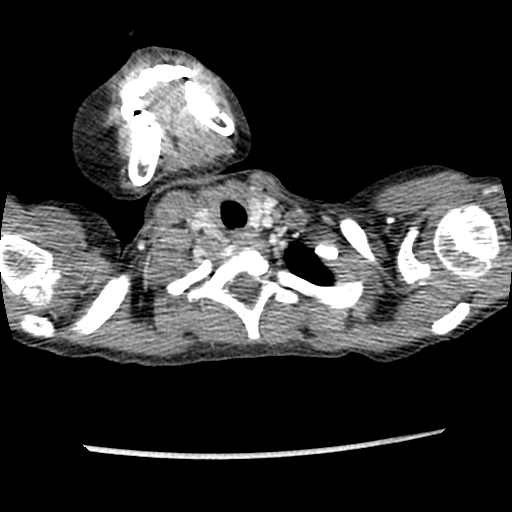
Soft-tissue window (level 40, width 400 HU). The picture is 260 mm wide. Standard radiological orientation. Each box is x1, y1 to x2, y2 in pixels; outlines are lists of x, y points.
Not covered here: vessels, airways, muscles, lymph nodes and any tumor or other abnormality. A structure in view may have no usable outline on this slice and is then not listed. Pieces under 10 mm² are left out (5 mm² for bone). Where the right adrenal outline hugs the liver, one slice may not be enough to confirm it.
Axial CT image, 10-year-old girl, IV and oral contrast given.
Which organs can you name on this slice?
Spinal canal, left lung and esophagus.
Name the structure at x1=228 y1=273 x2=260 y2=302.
Spinal canal.
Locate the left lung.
Outline [294, 243, 299, 243, 313, 252, 330, 275, 331, 280, 328, 284, 319, 285, 317, 283, 313, 283, 290, 270, 286, 263, 285, 255, 287, 249].
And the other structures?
Esophagus: x1=230 y1=228 x2=260 y2=244
Bones: outline [5, 234, 20, 235, 51, 256, 51, 267, 57, 272, 58, 277, 51, 285, 51, 295, 46, 301, 36, 304, 22, 293, 12, 292, 5, 282, 0, 269, 0, 244, 1, 238]; x1=22 y1=315 x2=52 y2=335; outline [119, 278, 123, 278, 125, 280, 126, 288, 117, 308, 94, 331, 89, 333, 82, 333, 78, 331, 76, 329, 76, 325, 88, 313, 104, 287, 110, 281]; outline [160, 64, 188, 68, 196, 89, 232, 121, 233, 130, 228, 135, 218, 133, 188, 109, 183, 90, 187, 81, 185, 77, 158, 83, 142, 98, 146, 102, 145, 109, 154, 115, 159, 126, 159, 154, 150, 178, 137, 185, 132, 181, 129, 172, 132, 129, 122, 112, 122, 106, 128, 85, 146, 69]; outline [205, 260, 208, 261, 211, 266, 211, 270, 205, 277, 190, 284, 182, 292, 178, 294, 170, 292, 169, 286, 173, 282, 185, 277, 195, 270]; outline [246, 249, 256, 251, 263, 258, 267, 264, 266, 270, 259, 275, 240, 271, 223, 285, 223, 289, 248, 310, 256, 306, 264, 283, 277, 283, 281, 273, 292, 274, 316, 286, 356, 282, 361, 287, 360, 293, 355, 302, 348, 307, 333, 307, 312, 293, 296, 291, 296, 299, 293, 302, 280, 301, 272, 293, 260, 312, 257, 323, 258, 334, 255, 338, 251, 338, 243, 320, 231, 308, 208, 297, 189, 296, 193, 290, 202, 287, 221, 266]; x1=316 y1=245 x2=337 y2=258; outline [349, 220, 358, 225, 363, 231, 370, 252, 369, 256, 365, 256, 357, 250, 344, 235, 342, 225, 344, 222]; outline [411, 230, 415, 231, 415, 237, 411, 246, 411, 251, 414, 257, 419, 262, 426, 264, 429, 267, 429, 274, 424, 278, 417, 279, 410, 283, 404, 278, 400, 271, 398, 265, 398, 255, 402, 243]; outline [460, 304, 467, 305, 467, 313, 465, 316, 451, 329, 443, 333, 436, 332, 433, 329, 434, 323]; outline [469, 206, 478, 207, 491, 219, 498, 247, 491, 260, 490, 269, 483, 275, 467, 279, 444, 264, 436, 252, 434, 238, 440, 222, 451, 210, 462, 210]
Skin surface: outline [149, 46, 185, 52, 217, 74, 231, 89, 245, 115, 250, 134, 249, 163, 273, 175, 298, 194, 339, 200, 385, 176, 420, 165, 445, 166, 493, 179, 501, 188, 510, 210, 510, 298, 498, 311, 461, 335, 392, 361, 360, 355, 273, 356, 147, 366, 99, 358, 68, 357, 23, 343, 12, 330, 1, 302, 1, 211, 15, 200, 66, 200, 94, 210, 124, 236, 136, 230, 141, 218, 138, 206, 107, 194, 78, 167, 72, 149, 72, 128, 78, 108, 86, 97, 131, 54]